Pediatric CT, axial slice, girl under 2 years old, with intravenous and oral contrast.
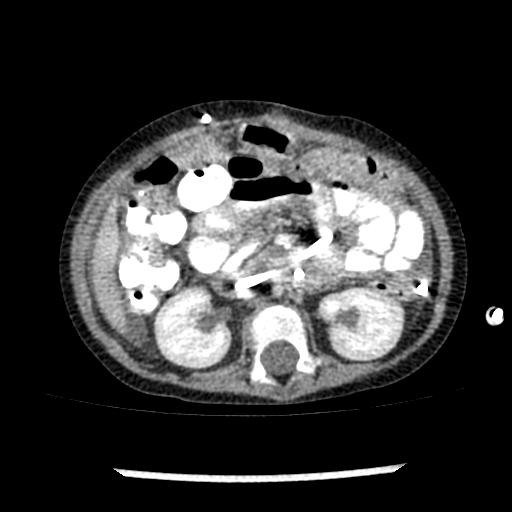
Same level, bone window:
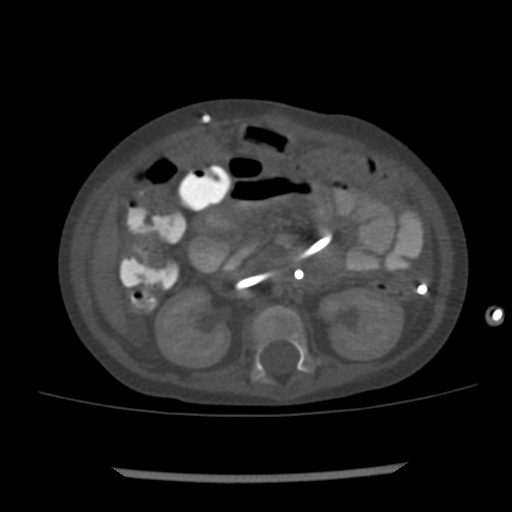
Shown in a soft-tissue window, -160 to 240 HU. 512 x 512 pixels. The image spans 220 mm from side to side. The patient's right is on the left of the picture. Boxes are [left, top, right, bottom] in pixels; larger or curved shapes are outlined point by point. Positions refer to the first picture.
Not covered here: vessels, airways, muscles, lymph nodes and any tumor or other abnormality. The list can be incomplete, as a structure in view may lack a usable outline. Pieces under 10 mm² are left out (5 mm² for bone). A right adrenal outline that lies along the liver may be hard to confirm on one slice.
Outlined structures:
| Organ or tissue | Where |
|---|---|
| Liver | outline 115,194 118,245 113,261 113,270 127,319 127,331 125,332 116,331 101,314 93,294 90,279 90,264 98,231 |
| Large bowel | outline 200,133 213,136 236,154 277,160 280,171 236,179 223,165 209,161 198,161 181,169 170,193 187,220 187,229 168,250 180,267 179,278 171,295 150,317 131,318 127,315 114,267 120,245 120,185 138,165; outline 373,280 378,280 393,286 410,284 415,289 417,297 412,301 404,301 398,299 392,295 371,288 368,285 |
| Right kidney | outline 196,286 204,286 207,289 213,307 213,311 196,326 206,331 218,322 224,322 230,333 230,343 224,356 216,363 201,368 185,367 168,360 157,345 154,329 156,315 161,307 179,291 |
| Small bowel | outline 322,146 372,156 388,165 406,183 427,215 432,278 414,277 407,283 393,284 378,278 341,277 336,288 311,294 290,285 294,272 292,250 280,243 269,243 245,258 235,270 216,270 208,275 190,265 187,241 193,220 181,206 175,192 189,170 201,164 214,164 221,166 234,181 253,180 279,175 285,163 |
| Duodenum | outline 270,245 280,245 289,250 292,271 286,281 274,284 271,287 272,292 267,300 225,298 212,291 210,286 211,275 217,272 235,272 247,259 |
| Stomach | outline 245,119 268,120 279,123 290,129 299,139 299,146 296,154 289,159 278,159 258,153 239,143 236,139 236,135 240,123 |
| Vertebral canal | outline 279,341 285,341 293,346 297,352 297,357 295,365 292,370 283,374 276,375 268,372 263,365 260,357 262,352 268,345 |
| Left kidney | outline 355,288 366,288 391,296 403,307 403,326 397,343 391,350 370,361 355,361 336,353 330,342 327,330 329,325 320,315 320,304 326,295 |
| Bone | outline 272,306 289,308 299,317 306,350 314,365 310,372 297,369 296,366 300,355 296,347 285,338 276,338 268,342 259,354 259,361 265,372 264,376 270,381 263,382 252,378 257,353 256,346 258,344 252,330 253,322 258,315 266,308 |
| Body surface (skin) | outline 214,101 272,102 321,117 358,120 393,139 432,174 448,196 459,220 465,243 467,275 459,311 448,335 422,363 387,383 346,395 285,404 238,404 203,402 173,393 146,391 112,374 87,347 68,312 59,270 62,235 77,196 103,160 126,139 169,114 |